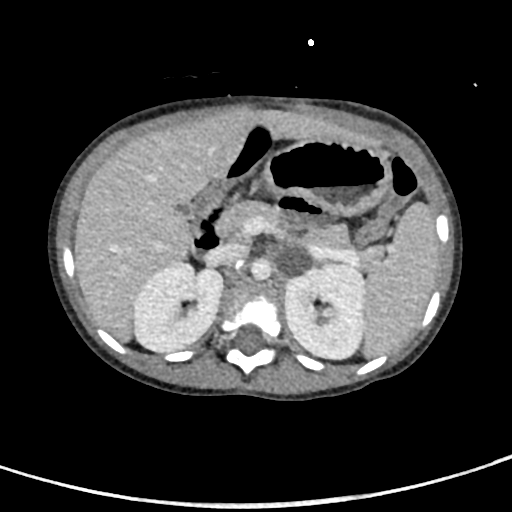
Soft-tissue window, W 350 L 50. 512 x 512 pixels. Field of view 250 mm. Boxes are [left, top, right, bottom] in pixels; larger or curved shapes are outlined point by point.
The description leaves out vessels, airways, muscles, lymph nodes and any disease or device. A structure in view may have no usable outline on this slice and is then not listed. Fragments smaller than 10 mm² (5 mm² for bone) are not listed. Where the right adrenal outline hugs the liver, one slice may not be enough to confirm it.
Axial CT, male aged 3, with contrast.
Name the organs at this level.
Liver, right kidney, gallbladder, large intestine, duodenum, pancreas, spinal canal, stomach, left kidney, small intestine and spleen.
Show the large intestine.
Outline 259,122 270,128 276,135 272,149 244,180 200,215 191,232 188,221 188,218 194,213 189,202 191,198 232,164 248,133; [274, 193, 338, 230]; outline 394,153 401,154 410,163 419,179 419,187 390,220 385,233 366,245 359,247 354,240 353,231 376,216 378,206 389,189 390,172 388,160.
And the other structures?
Liver: outline 246,109 310,114 380,138 383,142 373,146 324,135 285,138 266,123 256,122 245,135 230,164 202,185 186,203 177,201 173,205 188,224 189,240 185,251 142,282 133,301 130,338 123,341 113,339 93,315 82,291 75,263 76,223 93,173 122,146 150,131 197,116
Right kidney: outline 176,262 187,262 196,274 206,268 217,271 223,278 221,296 212,323 199,339 178,351 158,352 143,346 135,338 135,300 138,291 149,279
Gallbladder: [175, 203, 192, 217]
Duodenum: outline 224,200 231,202 229,207 223,213 219,223 219,228 224,242 220,247 206,253 202,259 198,260 193,256 190,249 190,241 194,228 205,212 214,205
Pancreas: outline 243,202 255,202 264,204 275,210 280,216 277,220 269,219 261,215 253,215 248,217 244,221 241,229 245,240 243,242 237,243 228,240 223,235 221,230 221,222 225,213 232,206; outline 317,231 332,236 345,244 347,248 344,249 324,246 308,241 308,236 312,232
Spinal canal: [233, 324, 265, 355]
Stomach: outline 310,137 360,144 378,151 388,170 388,186 382,199 359,215 344,216 302,193 270,190 263,178 267,158 280,148
Left kidney: outline 332,263 352,266 363,277 363,334 357,349 342,359 319,357 303,347 291,332 285,312 286,284 313,268
Small intestine: [322, 222, 349, 243]; [358, 244, 385, 273]
Spleen: outline 416,202 429,207 437,229 440,263 435,289 415,333 388,353 367,359 360,350 365,332 365,279 387,256 396,227 407,209
Bones: [64, 251, 73, 273]; [100, 332, 122, 351]; [167, 352, 190, 361]; outline 261,298 263,298 274,307 275,318 279,325 279,330 275,335 269,334 253,322 243,323 233,329 226,329 224,327 224,324 226,322 233,321 248,303 255,302; [228, 350, 272, 371]; [299, 356, 321, 369]; [360, 357, 384, 373]; [424, 294, 438, 322]; [436, 216, 447, 240]
Skin surface: outline 222,94 307,96 357,102 392,114 412,128 427,145 455,197 461,220 463,253 451,308 433,340 406,369 348,393 303,401 280,401 240,394 184,395 152,387 121,373 101,359 78,334 60,302 48,263 50,210 66,171 103,130 130,114 172,100